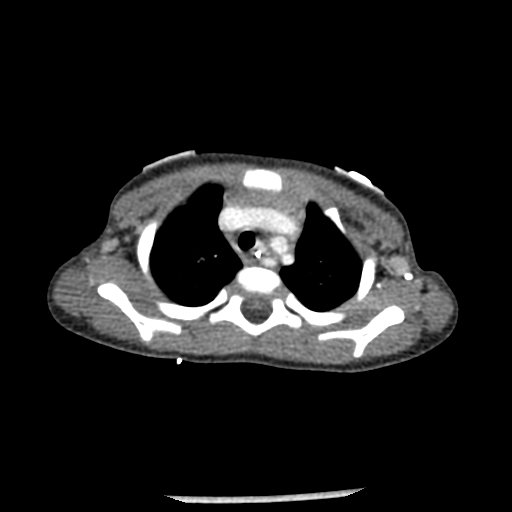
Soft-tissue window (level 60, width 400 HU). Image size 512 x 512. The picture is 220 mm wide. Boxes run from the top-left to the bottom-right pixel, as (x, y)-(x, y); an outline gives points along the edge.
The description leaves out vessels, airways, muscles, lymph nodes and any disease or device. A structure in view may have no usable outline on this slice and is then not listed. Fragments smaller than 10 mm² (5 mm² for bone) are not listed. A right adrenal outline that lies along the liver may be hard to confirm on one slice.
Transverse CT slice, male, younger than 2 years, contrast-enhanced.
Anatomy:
Right lung: outline (213, 187) (220, 193) (215, 222) (239, 266) (211, 299) (201, 304) (186, 304) (157, 281) (151, 262) (154, 242) (173, 214) (189, 205) (202, 191); area 12.3 cm²
Thymus: outline (240, 187) (252, 187) (268, 190) (301, 200) (305, 204) (303, 207) (303, 216) (300, 218) (293, 212) (285, 208) (270, 204) (251, 202) (225, 204) (224, 199) (226, 194); area 2.2 cm²
Vertebral canal: outline (249, 295) (262, 295) (266, 297) (271, 303) (271, 312) (264, 322) (259, 324) (252, 323) (243, 316) (240, 306) (245, 298)
Esophagus: (246, 247)-(272, 265)
Left lung: outline (311, 204) (335, 226) (360, 265) (359, 280) (354, 292) (340, 303) (324, 310) (312, 309) (304, 304) (281, 275) (282, 269) (295, 261) (296, 247); area 9.5 cm²
Bone: outline (105, 283) (112, 283) (116, 285) (125, 294) (132, 307) (139, 314) (147, 318) (164, 320) (178, 325) (180, 327) (179, 333) (165, 330) (155, 330) (148, 340) (143, 339) (136, 325) (131, 319) (112, 301) (99, 294) (97, 290) (99, 286); (138, 222)-(156, 272); outline (222, 290) (225, 290) (226, 292) (226, 299) (194, 319) (180, 319) (170, 317) (160, 309) (160, 303) (175, 304) (190, 308) (202, 307) (213, 301); outline (234, 295) (237, 295) (242, 299) (239, 310) (243, 317) (251, 324) (262, 324) (271, 315) (273, 311) (272, 302) (275, 299) (280, 299) (283, 302) (285, 309) (289, 313) (297, 316) (301, 323) (298, 327) (293, 327) (285, 323) (279, 323) (254, 335) (231, 321) (210, 321) (211, 315) (217, 313) (226, 306) (230, 301) (230, 298); outline (246, 268) (260, 268) (267, 270) (277, 276) (279, 283) (270, 292) (248, 290) (238, 280) (238, 275); outline (249, 170) (266, 170) (276, 173) (281, 179) (281, 188) (279, 190) (273, 190) (245, 185) (243, 182) (244, 176) (246, 172); outline (289, 294) (291, 294) (302, 306) (310, 311) (319, 313) (333, 312) (342, 314) (343, 316) (340, 320) (326, 325) (312, 324) (286, 303) (286, 298); outline (392, 305) (397, 306) (402, 310) (404, 315) (403, 319) (399, 323) (388, 326) (369, 341) (359, 356) (354, 355) (356, 343) (351, 338) (333, 337) (321, 340) (318, 338) (320, 334) (328, 332) (361, 329) (385, 308); (326, 208)-(343, 230); (358, 259)-(374, 300)
Body surface (skin): outline (180, 152) (239, 152) (293, 158) (343, 168) (364, 176) (395, 205) (405, 221) (417, 256) (451, 290) (457, 315) (449, 334) (432, 349) (405, 361) (376, 369) (340, 373) (254, 363) (194, 363) (162, 359) (115, 349) (67, 329) (54, 316) (48, 301) (54, 275) (100, 230) (116, 195) (131, 178) (149, 164)